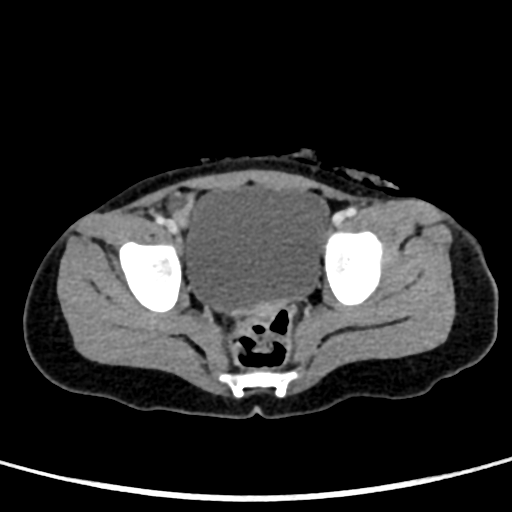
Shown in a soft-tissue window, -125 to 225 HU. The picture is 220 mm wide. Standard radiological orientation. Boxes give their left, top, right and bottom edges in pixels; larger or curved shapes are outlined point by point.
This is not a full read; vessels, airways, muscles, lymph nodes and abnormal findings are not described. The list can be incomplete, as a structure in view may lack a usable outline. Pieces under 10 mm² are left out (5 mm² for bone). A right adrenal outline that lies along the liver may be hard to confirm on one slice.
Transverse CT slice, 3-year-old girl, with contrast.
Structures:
| Structure | Location |
|---|---|
| Small intestine | left=173, top=192, right=196, bottom=229 |
| Large intestine | left=167, top=196, right=185, bottom=213 |
| Urinary bladder | outline (244, 186) (315, 194) (328, 205) (329, 221) (320, 245) (317, 279) (308, 293) (243, 312) (225, 312) (204, 304) (194, 293) (187, 270) (187, 241) (194, 207) (203, 195) (218, 189); 27.7 cm² |
| Rectum | outline (283, 306) (290, 309) (292, 316) (292, 340) (287, 362) (276, 368) (245, 369) (239, 367) (234, 362) (230, 351) (230, 335) (233, 328) (247, 318) (265, 319); 5.8 cm² |
| Uterus and cervix | left=251, top=304, right=276, bottom=316 |
| Bones | outline (128, 242) (139, 245) (171, 246) (174, 249) (180, 266) (180, 285) (177, 299) (168, 310) (160, 312) (146, 307) (131, 290) (120, 261) (120, 249); outline (257, 372) (273, 374) (287, 374) (294, 372) (296, 376) (287, 383) (285, 393) (282, 396) (277, 395) (277, 389) (275, 386) (256, 385) (243, 387) (243, 394) (239, 397) (234, 394) (232, 387) (227, 381) (223, 381) (220, 379) (222, 375) (236, 377); outline (363, 232) (370, 232) (381, 244) (380, 275) (377, 285) (364, 300) (356, 304) (345, 304) (336, 297) (328, 280) (326, 272) (327, 245) (335, 234) |
| Skin surface | outline (250, 154) (295, 156) (372, 190) (425, 200) (469, 226) (485, 245) (499, 297) (497, 330) (486, 354) (470, 367) (414, 397) (352, 399) (322, 411) (283, 419) (214, 419) (144, 411) (108, 399) (74, 393) (44, 376) (28, 352) (23, 318) (34, 275) (61, 234) (79, 218) (141, 180) (219, 156) |